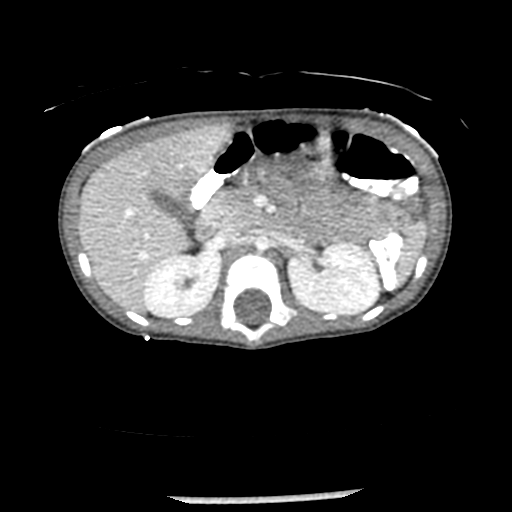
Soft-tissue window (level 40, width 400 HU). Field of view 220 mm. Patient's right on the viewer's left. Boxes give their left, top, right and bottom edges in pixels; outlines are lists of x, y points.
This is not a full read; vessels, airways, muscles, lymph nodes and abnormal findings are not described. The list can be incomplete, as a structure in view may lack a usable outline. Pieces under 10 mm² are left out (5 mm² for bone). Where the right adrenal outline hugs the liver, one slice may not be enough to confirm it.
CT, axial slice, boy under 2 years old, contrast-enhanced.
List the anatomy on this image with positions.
- Spinal canal: left=234, top=288, right=271, bottom=323
- Liver: outline (215, 124) (233, 127) (181, 196) (159, 184) (148, 190) (154, 205) (178, 222) (190, 244) (162, 255) (149, 266) (140, 289) (145, 313) (132, 311) (117, 303) (100, 287) (82, 248) (77, 215) (84, 185) (97, 168) (127, 148)
- Gallbladder: outline (156, 185) (166, 188) (172, 192) (192, 212) (193, 219) (187, 226) (182, 225) (178, 220) (155, 204) (151, 197) (150, 190) (153, 186)
- Spleen: outline (419, 220) (422, 220) (426, 225) (425, 241) (421, 252) (412, 269) (407, 277) (403, 280) (398, 276) (397, 273) (402, 248) (410, 228)
- Stomach: left=264, top=146, right=320, bottom=173
- Pancreas: left=220, top=184, right=262, bottom=233
- Duodenum: outline (229, 185) (236, 186) (237, 191) (227, 203) (216, 231) (207, 240) (202, 242) (196, 241) (193, 235) (193, 227) (197, 216) (207, 202) (219, 189)
- Small intestine: outline (322, 166) (328, 166) (331, 174) (344, 185) (403, 208) (412, 216) (413, 223) (405, 234) (391, 224) (371, 234) (365, 247) (350, 240) (333, 240) (319, 248) (313, 247) (306, 241) (303, 227) (278, 214) (275, 203) (261, 190) (261, 185) (269, 173) (294, 175)
- Large intestine: outline (269, 118) (287, 118) (367, 134) (405, 153) (416, 163) (421, 174) (424, 189) (422, 216) (417, 219) (400, 204) (358, 189) (339, 178) (331, 168) (326, 141) (321, 138) (290, 153) (257, 157) (223, 183) (195, 211) (184, 197) (205, 164) (235, 128); left=369, top=227, right=403, bottom=292
- Right kidney: outline (202, 250) (218, 251) (221, 258) (217, 285) (205, 307) (182, 317) (166, 318) (152, 314) (143, 298) (143, 283) (153, 264) (174, 253) (195, 255)
- Left kidney: outline (336, 242) (349, 242) (362, 248) (378, 276) (378, 299) (359, 313) (326, 314) (312, 311) (295, 299) (290, 287) (287, 274) (289, 258) (298, 253) (320, 256) (328, 245)
- Bones: left=78, top=253, right=90, bottom=276; left=127, top=311, right=147, bottom=325; left=178, top=319, right=189, bottom=323; outline (248, 255) (258, 255) (273, 265) (277, 275) (281, 301) (287, 308) (295, 312) (289, 313) (289, 318) (283, 325) (274, 323) (270, 321) (272, 303) (269, 296) (258, 287) (245, 288) (233, 300) (232, 307) (235, 321) (253, 332) (265, 324) (272, 325) (256, 339) (251, 340) (240, 330) (226, 328) (222, 325) (222, 309) (225, 300) (225, 289) (228, 285) (228, 271) (236, 260); left=325, top=314, right=334, bottom=319; left=363, top=306, right=382, bottom=320; left=416, top=257, right=426, bottom=277
- Skin surface: outline (314, 108) (361, 108) (387, 114) (412, 128) (435, 153) (449, 190) (451, 231) (439, 272) (414, 306) (398, 317) (361, 333) (261, 349) (242, 349) (135, 335) (107, 321) (88, 302) (78, 288) (62, 250) (58, 206) (68, 173) (95, 138) (127, 122) (180, 112) (247, 110) (276, 113)